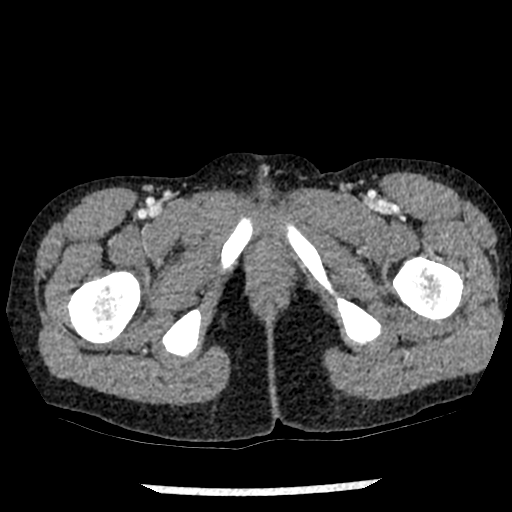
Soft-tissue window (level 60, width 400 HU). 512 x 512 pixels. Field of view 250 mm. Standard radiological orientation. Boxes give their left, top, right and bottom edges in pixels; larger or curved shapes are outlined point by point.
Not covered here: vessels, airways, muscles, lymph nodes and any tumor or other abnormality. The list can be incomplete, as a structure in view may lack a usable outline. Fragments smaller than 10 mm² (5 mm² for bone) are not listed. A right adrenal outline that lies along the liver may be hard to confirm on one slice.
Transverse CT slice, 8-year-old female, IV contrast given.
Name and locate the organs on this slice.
- Right proximal femur: outline (120, 271) (128, 272) (136, 279) (140, 290) (139, 304) (123, 331) (115, 339) (103, 343) (88, 341) (73, 327) (68, 309) (69, 300) (83, 284); 9.2 cm²
- Left proximal femur: outline (418, 257) (436, 261) (452, 269) (463, 281) (459, 303) (455, 310) (444, 319) (431, 319) (416, 313) (400, 299) (394, 290) (392, 281) (395, 275) (407, 261); 7.8 cm²
- Other bones: left=162, top=309, right=200, bottom=356; outline (243, 218) (248, 219) (251, 224) (252, 232) (250, 238) (233, 262) (228, 267) (225, 268) (223, 267) (221, 260) (221, 251) (223, 245); outline (289, 225) (293, 226) (315, 248) (320, 257) (325, 276) (330, 284) (332, 290) (331, 292) (315, 278) (294, 250) (287, 236) (287, 228); outline (338, 298) (342, 298) (354, 304) (374, 318) (380, 325) (379, 334) (373, 339) (364, 343) (360, 343) (351, 339) (345, 331) (344, 324) (338, 310)
- Skin surface: outline (233, 153) (291, 154) (325, 169) (338, 169) (374, 158) (428, 160) (465, 173) (487, 191) (510, 220) (510, 301) (489, 359) (465, 395) (402, 421) (371, 429) (343, 433) (278, 429) (252, 439) (223, 443) (174, 441) (134, 433) (67, 411) (46, 399) (22, 358) (7, 311) (14, 261) (37, 214) (62, 192) (91, 180) (126, 175) (180, 176)